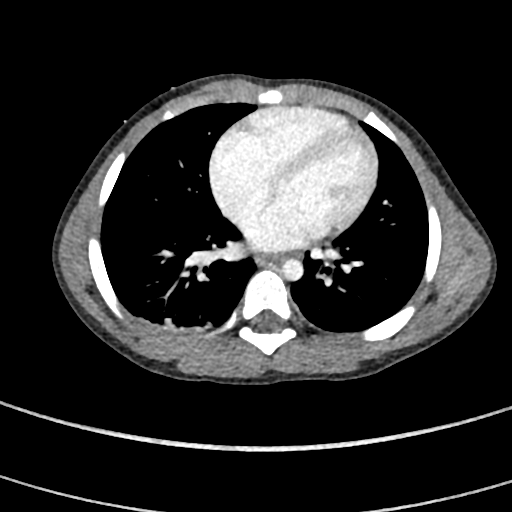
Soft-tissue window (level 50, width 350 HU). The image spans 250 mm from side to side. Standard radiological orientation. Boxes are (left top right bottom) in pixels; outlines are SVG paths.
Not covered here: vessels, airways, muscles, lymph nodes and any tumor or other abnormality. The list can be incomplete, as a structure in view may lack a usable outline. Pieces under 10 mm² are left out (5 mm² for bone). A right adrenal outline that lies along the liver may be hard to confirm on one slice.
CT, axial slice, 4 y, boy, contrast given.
Structures:
The spinal canal is at (253 309 280 332). Right lung at outline M218 104H247L252 108L220 133L207 158V187L211 199L221 217L238 235L217 243L215 234L207 233L204 240L209 246L206 249L190 248L171 285L161 295L145 300L147 304L163 300L161 317L152 320L145 315V310L141 314L131 311L110 280L102 252L106 205L126 161L155 128L195 108Z with a hole M174 146L185 170L179 168L175 156L169 151Z with a hole M160 247L175 249L182 257L161 266L158 258L149 260L145 256Z with a hole M162 275L167 276L162 282L141 292L139 290L145 283Z; outline M219 260L230 264L249 260L253 266V270L229 314L220 323H215L201 312L195 316L194 322H189L184 313L174 311L170 315L167 314L168 299L180 281L183 280L181 289L184 292L192 283L205 284L210 282L212 280L208 274L210 267Z. The left lung is at outline M367 126L396 146L417 181L427 217L425 262L415 288L398 309L359 329H327L311 321L292 296V287L306 275L308 259L317 263L314 282H320L326 289L333 287L344 295L351 294L361 302L365 300L336 278L338 272L348 276L356 268H366L392 282L378 267H370L361 258L351 257L348 254L350 247L339 241L366 213L379 185L380 156L366 130Z with a hole M384 197L395 202L390 210L379 203Z. Heart: outline M282 106L326 110L354 122L375 152L376 178L360 211L335 235L300 250L255 251L248 246L240 228L220 210L210 180V161L218 140L236 122L259 109Z. Esophagus: (258 252 281 267). The bones are at outline M92 239L95 240L99 246L105 271L115 297V306L119 315L108 305L94 279L89 261V243Z; outline M122 153L124 155V159L111 191L106 200L100 204V192L106 174L115 159Z; outline M245 327L249 328L253 333L259 334H280L285 329H290L295 332V335L279 345L270 354H267L257 346L240 336V331Z; (243 270 289 318); (259 90 281 103); outline M370 112H372L386 125L394 135V140L364 120Z; outline M409 307L413 308L412 314L404 325L395 333L381 340L366 339V331Z; (426 207 441 280). The skin surface is at outline M219 74L332 82L367 94L404 118L435 153L492 244L496 259L494 281L472 316L437 343L373 375L347 381H298L263 386L200 383L164 377L127 359L94 334L70 306L54 272L52 247L64 208L97 153L130 116L171 88Z.